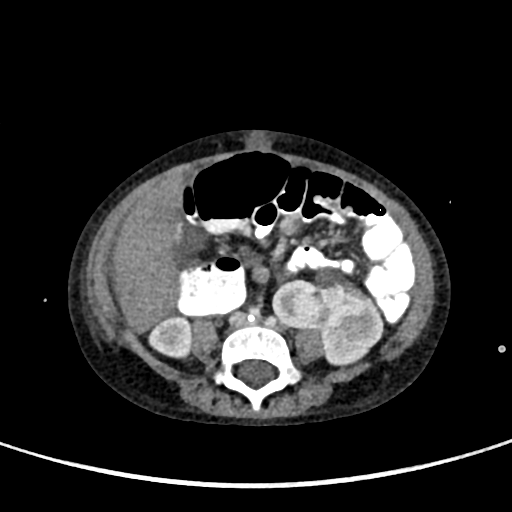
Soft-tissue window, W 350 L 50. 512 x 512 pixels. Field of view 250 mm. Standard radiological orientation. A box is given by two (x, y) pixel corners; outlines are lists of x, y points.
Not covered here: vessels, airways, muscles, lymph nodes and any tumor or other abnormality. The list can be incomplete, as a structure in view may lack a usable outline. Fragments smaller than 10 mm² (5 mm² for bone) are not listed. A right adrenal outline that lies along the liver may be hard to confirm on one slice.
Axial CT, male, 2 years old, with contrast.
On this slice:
Liver: outline (177, 172) (181, 175) (181, 182) (171, 225) (175, 310) (169, 317) (135, 332) (124, 318) (113, 286) (114, 246) (128, 214) (152, 189); area 18.0 cm²
Right kidney: outline (176, 317) (186, 320) (190, 329) (190, 345) (188, 352) (184, 357) (180, 358) (172, 357) (162, 353) (154, 348) (149, 342) (150, 334) (156, 326) (165, 320); area 3.2 cm²
Small bowel: outline (186, 185) (191, 186) (195, 213) (201, 228) (195, 226) (188, 226) (186, 228) (185, 235) (182, 241) (179, 245) (176, 245) (173, 242) (172, 236) (176, 221) (181, 210) (182, 189); outline (294, 167) (306, 180) (315, 170) (347, 178) (373, 194) (391, 215) (407, 242) (415, 273) (409, 305) (394, 324) (386, 322) (362, 283) (371, 261) (363, 252) (362, 232) (357, 222) (348, 220) (340, 225) (321, 218) (302, 224) (291, 235) (280, 230) (272, 232) (269, 235) (272, 241) (266, 249) (258, 244) (259, 240) (253, 233) (252, 214) (256, 208) (279, 195); outline (300, 244) (310, 245) (318, 248) (327, 260) (351, 260) (354, 263) (352, 273) (349, 275) (335, 267) (321, 267) (317, 269) (310, 269) (306, 265) (304, 265) (294, 275) (286, 277) (283, 273) (284, 264) (293, 250); area 28.7 cm²
Large bowel: outline (228, 251) (236, 254) (245, 266) (247, 281) (245, 303) (225, 315) (215, 317) (196, 317) (181, 313) (177, 307) (178, 269) (203, 262); outline (246, 150) (268, 151) (306, 164) (312, 171) (306, 179) (295, 166) (289, 168) (279, 192) (251, 212) (249, 237) (213, 235) (204, 229) (196, 211) (194, 176) (204, 166); (252, 265)-(269, 283); area 24.5 cm²
Left kidney: outline (290, 280) (303, 280) (317, 288) (334, 287) (371, 303) (383, 323) (379, 339) (351, 363) (329, 363) (324, 353) (322, 333) (318, 328) (289, 326) (273, 309) (272, 298) (275, 292); area 13.7 cm²
Bone: outline (250, 327) (265, 328) (278, 334) (285, 342) (291, 365) (298, 375) (297, 380) (293, 383) (288, 382) (281, 389) (265, 395) (257, 409) (254, 409) (252, 402) (243, 393) (229, 388) (222, 381) (216, 380) (216, 377) (219, 374) (223, 375) (226, 370) (222, 359) (224, 342) (238, 330) with a hole (254, 357) (265, 359) (280, 370) (277, 379) (258, 390) (249, 388) (234, 378) (229, 371) (232, 363)
Body surface (skin): outline (233, 130) (287, 132) (338, 148) (370, 166) (404, 192) (435, 231) (449, 271) (449, 313) (425, 368) (410, 385) (388, 401) (348, 417) (283, 429) (194, 423) (153, 413) (129, 401) (107, 385) (86, 360) (72, 328) (67, 289) (70, 261) (88, 219) (123, 180) (145, 164) (197, 138)